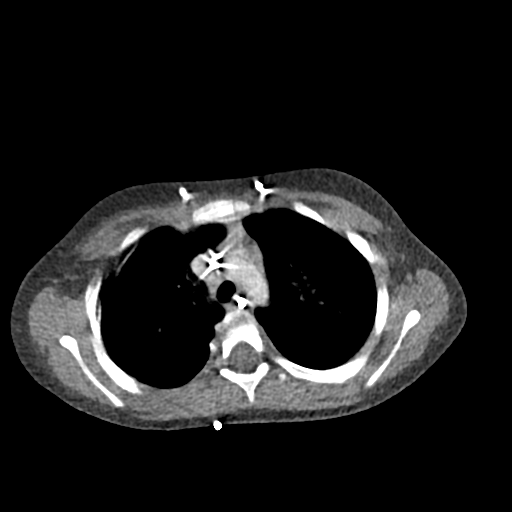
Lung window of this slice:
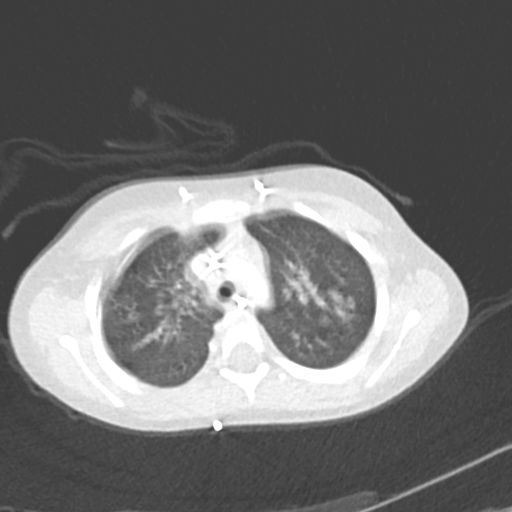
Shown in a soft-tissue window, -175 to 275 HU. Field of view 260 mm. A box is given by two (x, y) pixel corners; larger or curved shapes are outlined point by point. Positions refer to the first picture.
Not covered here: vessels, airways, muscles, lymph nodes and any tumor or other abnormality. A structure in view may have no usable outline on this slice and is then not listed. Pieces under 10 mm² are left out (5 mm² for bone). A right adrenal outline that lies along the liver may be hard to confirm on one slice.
CT, axial slice, male, 3 years old, contrast given.
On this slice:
[{"structure": "vertebral canal", "location": ["(228, 342)-(259, 373)"]},
{"structure": "right lung", "location": ["outline (208, 224) (222, 226) (224, 236) (215, 246) (195, 255) (189, 262) (189, 270) (195, 281) (205, 288) (210, 300) (216, 298) (218, 288) (226, 281) (233, 284) (234, 291) (221, 305) (223, 316) (213, 327) (209, 354) (202, 368) (186, 383) (176, 387) (149, 385) (127, 373) (108, 353) (101, 330) (102, 286) (152, 230) (168, 226) (184, 234)"]},
{"structure": "left lung", "location": ["outline (282, 209) (313, 220) (347, 241) (363, 257) (373, 277) (373, 323) (360, 346) (333, 367) (317, 369) (292, 361) (277, 348) (256, 317) (257, 310) (268, 308) (272, 299) (267, 259) (250, 233) (250, 218)"]},
{"structure": "thymus", "location": ["outline (238, 220) (245, 231) (256, 243) (261, 254) (263, 267) (244, 247) (234, 243) (228, 237) (229, 226) (233, 222)"]},
{"structure": "esophagus", "location": ["(231, 290)-(252, 311)"]},
{"structure": "bone", "location": ["outline (64, 335) (68, 335) (76, 341) (79, 355) (83, 364) (98, 382) (121, 402) (121, 405) (116, 405) (88, 377) (74, 355) (60, 343) (60, 338)", "outline (98, 283) (99, 286) (95, 300) (94, 313) (97, 320) (99, 317) (99, 339) (101, 347) (109, 359) (134, 381) (139, 391) (138, 392) (128, 391) (118, 385) (98, 361) (92, 341) (94, 335) (90, 324) (90, 319) (86, 312) (86, 292) (89, 287) (95, 288)", "(122, 231)-(142, 247)", "(194, 201)-(250, 221)", "outline (262, 363) (265, 363) (268, 369) (253, 389) (252, 401) (250, 400) (246, 391) (241, 386) (231, 381) (220, 373) (222, 369) (227, 369) (237, 374) (252, 374)", "outline (249, 321) (251, 321) (254, 324) (258, 332) (258, 335) (261, 340) (262, 349) (260, 351) (257, 351) (248, 342) (240, 340) (231, 348) (229, 354) (224, 358) (222, 343) (227, 337) (230, 329) (241, 324) (247, 324)", "(224, 312)-(239, 323)", "outline (362, 356) (366, 357) (364, 364) (354, 375) (342, 382) (315, 382) (308, 379) (296, 377) (277, 361) (277, 359) (280, 358) (304, 368) (324, 371) (337, 368)", "(295, 204)-(325, 222)", "(347, 232)-(378, 262)", "outline (411, 310) (416, 310) (419, 313) (420, 318) (415, 324) (407, 330) (401, 338) (399, 346) (379, 376) (372, 384) (368, 385) (367, 383) (370, 377) (392, 353) (394, 347) (400, 338) (405, 317)", "(375, 287)-(388, 334)"]},
{"structure": "body surface (skin)", "location": ["outline (294, 168) (333, 169) (369, 185) (446, 264) (461, 286) (466, 307) (459, 333) (443, 354) (403, 390) (363, 411) (329, 419) (152, 430) (119, 425) (85, 413) (44, 388) (23, 366) (14, 348) (10, 329) (11, 310) (18, 288) (31, 267) (99, 200) (120, 189) (148, 182) (250, 176)"]}]